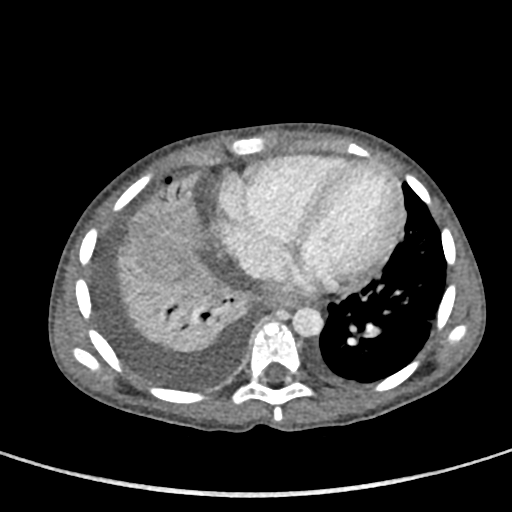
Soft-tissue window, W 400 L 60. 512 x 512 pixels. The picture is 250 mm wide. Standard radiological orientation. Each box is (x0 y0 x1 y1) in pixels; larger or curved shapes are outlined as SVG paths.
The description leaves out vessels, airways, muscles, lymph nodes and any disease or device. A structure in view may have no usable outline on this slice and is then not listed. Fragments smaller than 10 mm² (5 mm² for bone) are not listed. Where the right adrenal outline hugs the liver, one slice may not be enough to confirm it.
Axial CT, girl aged 5, contrast given.
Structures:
Vertebral canal: (266 363 285 382). Left lung at outline M404 185L425 205L439 232L445 261L440 297L433 316L425 319L427 338L402 367L372 381L345 377L332 370L320 347V337L330 315L329 306H338L352 295L365 304L371 296L379 297L386 287L382 278L384 269L396 247L407 237L408 210Z with a hole M398 286L406 291L389 300L387 297Z with a hole M352 319L360 328L370 319L386 330L373 340L362 339L356 348L344 346L340 349L347 336L345 327Z. The heart is at outline M300 153L346 156L375 162L388 168L397 180L404 205L402 228L378 271L358 287L321 296L268 289L233 263L214 234L211 218L216 193L220 178L228 168L261 158Z. The esophagus is at outline M288 292L294 293L296 295L297 304L294 307H267L265 302V297L267 294Z. Liver: outline M160 228L174 230L182 234L186 240L185 248L181 251H169L155 246L152 242V235L157 229Z. Bone at (74 349 97 368); (76 280 90 316); (80 231 95 262); outline M92 331L99 334L106 341L115 354L119 365L117 369L112 367L102 357L94 346L90 338V333Z; outline M144 177L148 179L145 185L123 206L116 208V203L123 193L138 180Z; outline M155 388L190 392L197 394L200 397L196 401L188 403L167 401L157 397L153 393V390Z; (234 138 261 153); outline M273 322L290 332L295 344L298 365L296 369L291 370L277 361H272L261 371L257 381L272 390L298 383L306 387L310 393L293 397L277 405L253 397L237 402L234 399L235 394L253 379L252 350L256 335L267 324Z; (274 408 281 419); (349 144 365 155); (378 363 415 390); (407 176 429 201); outline M450 287H452L455 291L453 305L446 321L443 325L440 326L438 324V311L444 294Z; (442 230 455 262); (450 326 464 340). Body surface (skin): outline M287 122L341 125L381 138L417 163L441 191L465 234L484 291L483 334L466 364L433 392L384 415L350 425L306 431L267 428L234 433L201 431L117 409L77 388L60 370L52 354L48 311L62 251L87 206L122 171L162 146L207 132Z.